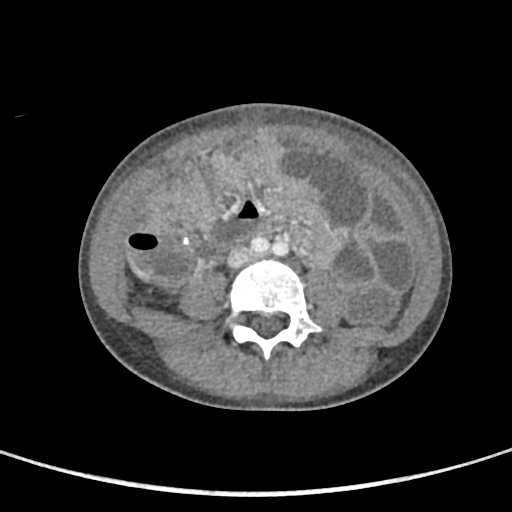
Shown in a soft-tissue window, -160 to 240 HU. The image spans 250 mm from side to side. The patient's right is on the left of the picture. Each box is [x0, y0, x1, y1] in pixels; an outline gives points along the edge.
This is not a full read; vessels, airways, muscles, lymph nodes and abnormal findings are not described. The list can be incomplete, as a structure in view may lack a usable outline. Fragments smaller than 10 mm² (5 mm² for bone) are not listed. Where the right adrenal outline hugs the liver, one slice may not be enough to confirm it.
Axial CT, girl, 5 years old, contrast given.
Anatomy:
[{"structure": "large intestine", "location": ["outline 142,228 157,230 176,238 198,259 198,269 173,293 142,281 133,273 129,265 124,247 125,237", "outline 374,279 386,284 399,298 398,312 385,325 355,325 348,322 343,309 344,296 347,292"]},
{"structure": "small intestine", "location": ["outline 260,133 302,138 333,148 363,166 388,189 401,208 409,231 415,273 407,290 399,295 384,281 372,277 341,293 327,273 304,265 302,260 308,252 292,242 288,231 271,236 253,236 225,253 205,257 167,231 150,226 128,226 140,199 177,163 226,140 with a hole 253,178 261,179 270,186 284,185 287,188 283,193 266,192 262,196 263,202 273,212 288,216 285,221 261,218 251,199 243,203 231,220 223,222 220,219 219,210 213,204 215,197 with a hole 197,228 208,233 206,241 197,240 192,235 191,232"]},
{"structure": "skeleton", "location": ["outline 263,261 279,262 297,276 302,285 307,315 320,328 318,331 310,331 298,346 286,340 279,341 271,348 267,358 255,341 238,342 233,335 234,327 239,325 250,328 268,340 290,325 290,315 281,310 265,312 242,309 235,314 230,297 239,274 249,266"]},
{"structure": "outer skin contour", "location": ["outline 255,102 318,108 374,130 402,152 417,169 445,224 451,250 452,279 447,307 434,337 415,363 398,378 348,403 302,411 257,411 213,407 184,399 149,383 121,364 97,336 84,308 78,278 80,244 94,201 115,167 140,142 166,126 213,109"]}]